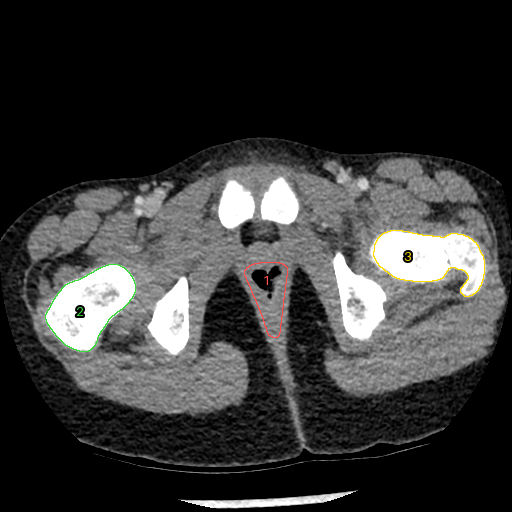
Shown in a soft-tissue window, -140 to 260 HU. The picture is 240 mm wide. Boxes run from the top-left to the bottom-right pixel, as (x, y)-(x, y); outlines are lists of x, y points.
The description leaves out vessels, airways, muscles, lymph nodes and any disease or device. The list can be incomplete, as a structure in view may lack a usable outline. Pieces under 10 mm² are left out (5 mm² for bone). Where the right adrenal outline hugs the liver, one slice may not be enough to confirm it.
Axial CT, girl, 7 years old, contrast-enhanced.
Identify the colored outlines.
1: rectum
2: upper right femur
3: upper left femur
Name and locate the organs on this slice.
Upper right femur at outline (108, 264) (118, 264) (130, 273) (135, 283) (135, 292) (129, 302) (108, 320) (90, 350) (73, 349) (55, 335) (46, 322) (45, 314) (65, 284). Rectum: (244, 262)-(287, 337). The bladder is at (249, 219)-(273, 237). Upper left femur at outline (390, 230) (441, 237) (457, 233) (471, 238) (478, 245) (484, 259) (484, 274) (478, 290) (472, 295) (464, 296) (460, 288) (468, 276) (463, 270) (454, 267) (449, 268) (442, 278) (432, 281) (404, 280) (389, 274) (378, 265) (373, 251) (377, 238). Remaining bones at (148, 277)-(189, 354); (218, 180)-(254, 228); (260, 177)-(298, 223); outline (338, 253) (343, 256) (346, 265) (354, 274) (362, 275) (374, 281) (386, 296) (382, 303) (383, 319) (372, 330) (370, 336) (364, 339) (352, 337) (343, 325) (339, 291) (333, 268) (333, 259). Body surface (skin) at outline (253, 137) (286, 139) (343, 153) (412, 152) (443, 156) (474, 166) (497, 183) (510, 209) (510, 302) (479, 378) (456, 413) (436, 432) (410, 443) (384, 445) (354, 453) (303, 455) (241, 467) (189, 467) (129, 457) (88, 444) (74, 434) (49, 405) (20, 353) (1, 302) (1, 231) (33, 204) (68, 186) (96, 179) (150, 174) (211, 146).